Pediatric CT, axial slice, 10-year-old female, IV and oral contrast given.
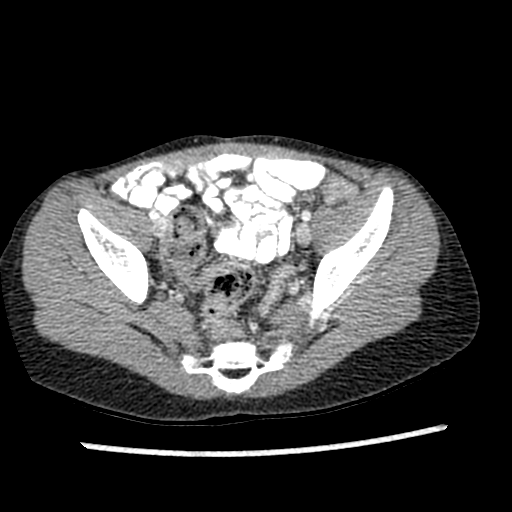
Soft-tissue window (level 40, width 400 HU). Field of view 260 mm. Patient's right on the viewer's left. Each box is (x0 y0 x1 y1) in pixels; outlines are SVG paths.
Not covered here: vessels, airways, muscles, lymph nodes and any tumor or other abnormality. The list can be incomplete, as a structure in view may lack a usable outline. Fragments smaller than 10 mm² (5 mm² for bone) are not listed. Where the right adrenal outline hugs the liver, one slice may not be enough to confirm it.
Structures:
- Small intestine: outline M217 153L306 159L326 167L318 185L298 189L293 199L282 205L293 216L290 246L286 253L261 263L218 251L213 245L214 231L229 219L231 209L227 206L216 215L197 192L178 202L164 215L154 208L113 195L109 190L119 176L140 164L185 163Z
- Large intestine: outline M181 204H191L200 209L210 261L237 259L251 264L257 271V285L239 308V317L245 328L239 339L211 341L201 324L202 293L188 294L179 290L159 269L158 241L166 232L169 213Z; outline M299 258L305 259L307 262V266L288 281L281 299L269 315L262 319L257 317L254 313V310L266 290L269 276L274 268L280 263Z; (322 173 360 205)
- Bones: outline M81 210L88 211L102 225L124 238L141 253L147 269V290L142 301L136 302L130 299L98 266L86 244L78 222V215Z; outline M233 342H242L253 346L256 357L255 364L259 368L281 346H289L290 352L280 368L263 372L249 387L240 392L222 389L214 383L207 373H190L184 367L183 360L187 356L193 359L194 365L197 368L211 367L214 363L212 358L214 349L222 344Z with a hole M222 367H247L250 372L240 379L231 380L219 372Z; outline M386 188L391 191L393 201L389 226L383 241L326 310V315L314 316L312 314L314 280L320 262L328 253L345 244L361 229L380 194Z
- Skin surface: outline M194 135L295 138L387 162L408 172L448 218L469 265L479 300L478 325L470 342L443 363L371 397L331 409L280 416L155 421L101 409L39 384L24 363L1 300V247L20 216L45 188L68 173L109 164L165 142Z